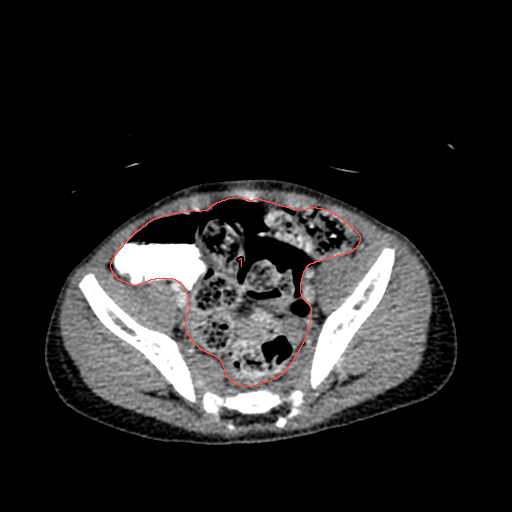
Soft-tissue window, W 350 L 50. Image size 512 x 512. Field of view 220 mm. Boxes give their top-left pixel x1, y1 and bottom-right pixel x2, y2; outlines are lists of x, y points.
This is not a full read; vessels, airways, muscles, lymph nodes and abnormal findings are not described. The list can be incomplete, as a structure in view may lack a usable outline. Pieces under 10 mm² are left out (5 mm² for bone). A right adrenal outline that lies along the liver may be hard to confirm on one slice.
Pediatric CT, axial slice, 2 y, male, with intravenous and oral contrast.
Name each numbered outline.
1: large bowel
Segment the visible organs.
[{"structure": "large bowel", "location": ["outline [233, 197, 261, 199, 299, 209, 322, 208, 343, 219, 360, 235, 360, 241, 352, 251, 306, 267, 300, 283, 301, 295, 311, 307, 305, 339, 281, 375, 252, 386, 242, 386, 230, 380, 221, 361, 192, 341, 185, 328, 189, 298, 179, 282, 171, 278, 156, 278, 131, 285, 118, 279, 110, 268, 117, 251, 150, 220, 176, 212, 205, 210, 216, 202]"]},
{"structure": "bone", "location": ["outline [89, 274, 93, 275, 103, 291, 136, 323, 166, 335, 176, 344, 189, 372, 195, 397, 193, 401, 182, 395, 142, 352, 116, 335, 100, 320, 79, 285]", "outline [257, 391, 266, 391, 272, 395, 276, 395, 279, 398, 279, 402, 267, 410, 261, 412, 243, 412, 238, 409, 219, 404, 217, 406, 217, 410, 214, 413, 207, 411, 204, 407, 204, 395, 207, 392, 216, 395, 225, 402, 227, 398, 235, 397, 239, 394]", "x1=278 y1=420 x2=284 y2=425", "x1=291 y1=391 x2=302 y2=405", "x1=291 y1=408 x2=297 y2=415", "outline [385, 248, 393, 250, 393, 263, 380, 300, 354, 333, 328, 373, 316, 386, 312, 386, 310, 380, 312, 363, 318, 338, 326, 320, 353, 293]"]},
{"structure": "body surface (skin)", "location": ["outline [256, 179, 292, 182, 333, 196, 395, 229, 420, 251, 444, 289, 455, 325, 456, 359, 444, 385, 424, 400, 362, 421, 300, 437, 249, 444, 208, 445, 149, 439, 107, 426, 71, 408, 59, 396, 49, 377, 45, 341, 54, 305, 72, 270, 117, 227, 175, 192, 203, 183]"]}]